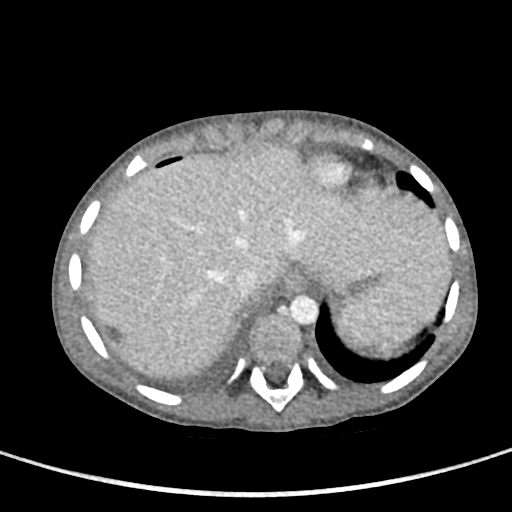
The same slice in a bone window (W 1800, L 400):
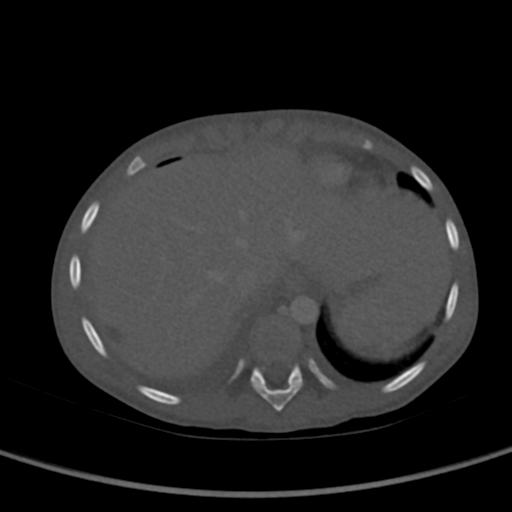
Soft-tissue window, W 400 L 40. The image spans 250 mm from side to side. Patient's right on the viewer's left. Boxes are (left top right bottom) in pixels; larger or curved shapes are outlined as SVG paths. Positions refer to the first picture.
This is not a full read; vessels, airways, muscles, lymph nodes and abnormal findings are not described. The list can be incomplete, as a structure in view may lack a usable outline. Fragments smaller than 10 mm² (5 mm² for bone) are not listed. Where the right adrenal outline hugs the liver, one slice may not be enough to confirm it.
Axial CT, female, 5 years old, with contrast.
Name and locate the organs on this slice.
The spinal canal is at (267 362 287 382). Left lung at outline M322 314L324 315L327 327L339 345L356 358L368 362H395L412 353L429 338L430 342L427 348L409 366L402 369L396 375L378 381H357L343 375L322 352L316 338V325Z; (397 173 429 202). Heart at outline M319 152L335 153L343 156L349 161L352 167V173L348 183L344 187L334 190H326L316 185L310 179L307 171V161L311 155Z; outline M363 171L372 172L377 179L379 192L375 197L363 198L360 197L356 192V178Z. The esophagus is at outline M293 271L303 275L306 278L307 288L303 292L292 293L288 292L284 288V276L287 273Z. Liver at outline M276 150L297 154L311 184L340 198L374 200L384 194L397 193L423 204L443 229L447 254L340 285L323 282L296 256L285 257L267 285L258 283V275L253 269L243 267L235 275L243 299L237 325L225 348L208 367L189 375L158 376L129 365L119 354L124 339L122 332L97 317L92 298L91 243L107 205L140 176L185 160L217 162Z. The spleen is at outline M446 256L451 260V276L439 309L428 325L391 350L358 348L342 338L338 330V313L346 299L365 291L392 270Z. Bones: (69 254 81 289); (80 201 99 233); outline M82 317H85L93 326L102 341L107 354L106 357L101 355L94 348L88 339L82 326Z; (126 156 146 176); outline M138 386H146L163 391L177 396L180 399V401L176 404H166L158 402L140 392L137 388Z; (232 359 244 378); outline M296 364L301 373L302 384L300 388L278 411L253 387L250 381L252 372L254 368H258L263 376L265 385L269 389H285L288 386V377Z; outline M310 358L315 362L316 366L321 373L334 384L335 386L333 388L325 386L310 369L308 364V360Z; outline M422 361L425 362L423 369L412 380L393 391H382V388L386 384Z; (410 165 433 191); (445 218 459 250); (445 282 458 321). The skin surface is at outline M279 109L324 111L365 122L402 144L436 176L453 200L471 246L477 283V314L473 332L459 357L432 384L407 403L382 414L329 427L281 433L206 429L162 421L95 385L77 369L64 351L52 311V273L60 238L89 187L117 157L143 138L199 117Z.